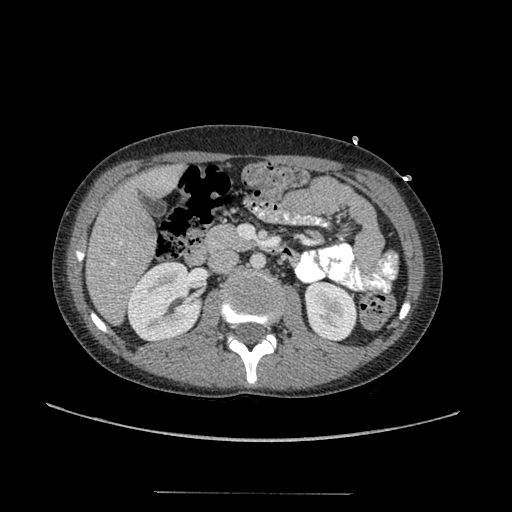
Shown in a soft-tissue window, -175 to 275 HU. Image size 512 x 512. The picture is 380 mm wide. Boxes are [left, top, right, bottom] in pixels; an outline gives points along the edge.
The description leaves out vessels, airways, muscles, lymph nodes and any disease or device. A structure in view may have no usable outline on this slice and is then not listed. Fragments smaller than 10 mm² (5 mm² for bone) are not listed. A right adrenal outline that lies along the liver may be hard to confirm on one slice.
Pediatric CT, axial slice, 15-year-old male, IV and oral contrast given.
Outlined structures:
[{"structure": "liver", "location": ["outline 179,163 187,167 165,196 156,197 135,188 139,206 155,224 156,242 149,262 129,290 123,321 114,325 99,313 86,284 88,243 95,222 106,201 127,180 153,168"]},
{"structure": "right kidney", "location": ["outline 164,262 177,262 186,269 183,286 165,307 166,309 171,311 182,302 197,300 201,302 201,307 195,322 185,332 167,339 148,340 139,336 132,327 127,314 128,301 143,274"]},
{"structure": "gallbladder", "location": ["outline 137,190 144,192 152,198 160,200 166,207 164,213 159,217 155,217 147,211 139,200"]},
{"structure": "large intestine", "location": ["outline 207,163 223,168 230,176 232,182 229,192 233,197 233,203 214,211 217,215 216,220 186,255 179,259 156,260 159,222 181,199 176,191 178,182 191,164 202,167", "[241, 160, 309, 202]", "[359, 291, 395, 330]"]},
{"structure": "duodenum", "location": ["[187, 243, 207, 265]", "outline 282,244 291,248 299,254 300,258 295,266 292,265 284,255 267,253 261,249 263,247 274,248"]},
{"structure": "pancreas", "location": ["[205, 223, 257, 251]"]},
{"structure": "spinal canal", "location": ["[234, 321, 265, 344]"]},
{"structure": "small intestine", "location": ["outline 319,175 342,181 376,209 378,226 386,241 383,254 390,250 399,253 399,273 388,290 355,291 322,279 304,282 296,275 294,269 304,251 328,242 347,241 352,244 355,241 355,234 360,228 343,208 331,214 325,225 275,224 249,213 242,202 247,198 279,204 288,192 305,188"]},
{"structure": "left kidney", "location": ["[305, 281, 356, 341]"]},
{"structure": "bones", "location": ["[76, 251, 83, 260]", "[91, 313, 106, 331]", "outline 224,304 228,304 237,314 242,313 249,315 266,316 267,319 263,323 255,321 231,323 226,319 222,313 222,306", "outline 268,335 272,335 275,338 276,344 274,350 269,354 264,354 259,359 256,365 256,379 254,382 250,383 246,378 246,370 241,357 237,352 231,349 228,340 230,337 232,339 237,340 240,343 242,343 250,352 255,346 261,343", "[400, 303, 409, 318]"]},
{"structure": "skin surface", "location": ["outline 216,124 263,126 352,141 407,179 427,212 437,237 441,255 441,290 427,328 407,355 390,370 363,385 315,397 240,395 201,399 162,393 128,381 103,367 74,336 56,301 52,258 62,216 76,189 96,165 129,144 173,130"]}]